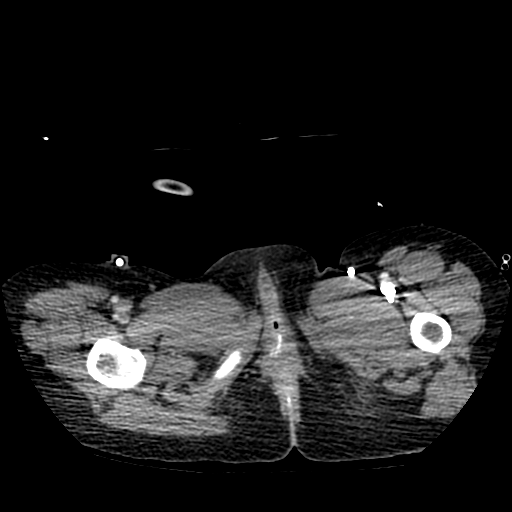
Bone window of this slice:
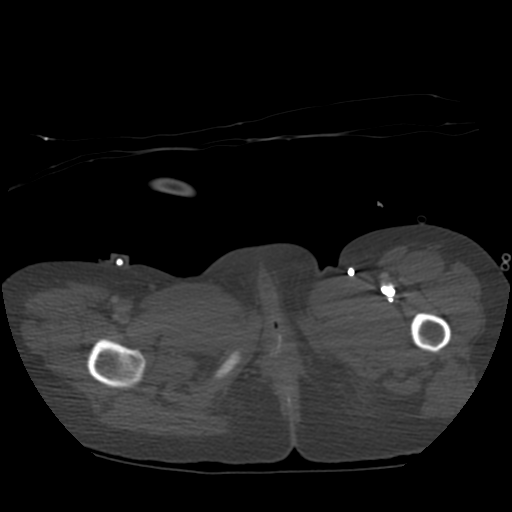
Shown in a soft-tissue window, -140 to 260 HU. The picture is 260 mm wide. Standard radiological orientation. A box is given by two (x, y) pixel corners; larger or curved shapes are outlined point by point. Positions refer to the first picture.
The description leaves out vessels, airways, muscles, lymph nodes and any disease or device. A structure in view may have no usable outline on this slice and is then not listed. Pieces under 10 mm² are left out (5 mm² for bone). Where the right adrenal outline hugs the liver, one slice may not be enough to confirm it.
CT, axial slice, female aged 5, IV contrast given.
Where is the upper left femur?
Outline (418, 312) (428, 312) (435, 314) (447, 322) (451, 331) (451, 335) (449, 342) (444, 347) (437, 351) (434, 351) (423, 349) (414, 342) (411, 336) (411, 323) (414, 315); area 3.3 cm².
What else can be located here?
- Upper right femur: outline (100, 338) (110, 340) (131, 349) (136, 349) (143, 355) (145, 359) (144, 368) (140, 378) (135, 383) (124, 387) (114, 387) (90, 375) (87, 367) (88, 357) (94, 344); area 5.6 cm²
- Remaining bones: (216, 352)-(239, 377)
- Body surface (skin): outline (416, 224) (450, 230) (482, 248) (510, 281) (510, 300) (483, 372) (461, 408) (425, 446) (386, 459) (320, 463) (291, 455) (268, 463) (247, 465) (168, 463) (122, 457) (90, 447) (58, 418) (42, 396) (20, 354) (1, 300) (1, 285) (11, 276) (29, 266) (46, 262) (102, 262) (119, 269) (141, 265) (186, 277) (202, 272) (237, 250) (287, 244) (304, 250) (323, 264) (329, 264) (355, 240) (367, 234)